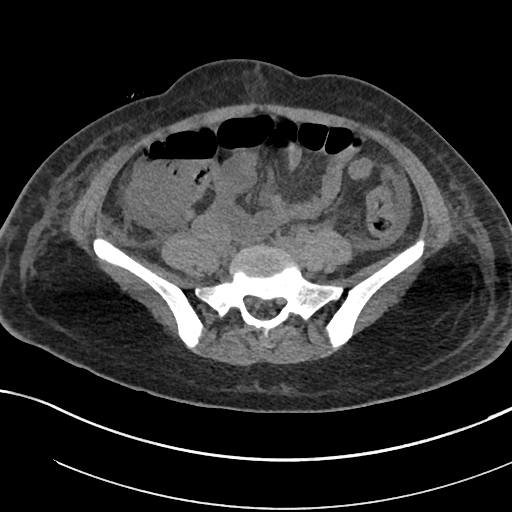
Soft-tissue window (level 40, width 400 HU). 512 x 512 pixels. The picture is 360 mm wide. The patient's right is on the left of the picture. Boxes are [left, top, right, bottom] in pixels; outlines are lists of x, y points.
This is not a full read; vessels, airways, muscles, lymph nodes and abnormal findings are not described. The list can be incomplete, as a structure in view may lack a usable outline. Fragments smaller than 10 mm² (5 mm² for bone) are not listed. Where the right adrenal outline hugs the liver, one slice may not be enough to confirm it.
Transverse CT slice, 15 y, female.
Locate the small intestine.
Outline 252,114 342,126 353,130 364,142 360,152 346,163 337,196 331,205 313,218 291,218 264,238 242,247 224,262 209,246 190,232 177,230 176,226 191,209 198,215 205,212 215,196 210,190 216,164 232,155 217,142 220,123 228,118 with a hole 264,144 275,144 288,153 287,169 290,172 295,170 303,151 324,154 328,161 318,194 299,204 276,194 273,191 276,182 271,178 262,185 258,195 264,208 255,215 244,211 235,199 255,183 256,150.
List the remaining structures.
Large intestine: outline 201,126 214,131 217,145 211,178 203,193 187,211 172,219 157,220 138,214 130,205 128,188 132,168 140,152 161,136; outline 360,157 369,158 374,164 374,170 370,177 361,180 355,180 352,179 349,175 349,166 352,161; outline 374,186 383,186 388,190 393,201 395,213 395,224 392,231 390,234 381,237 376,237 369,232 366,220 367,205 365,196 368,191
Bones: outline 97,239 104,240 147,270 173,284 182,292 201,324 197,342 193,346 189,346 180,337 174,313 160,293 130,270 100,257 94,249 94,242; outline 251,246 273,248 284,253 307,282 320,287 339,287 339,296 321,305 307,318 290,311 277,325 267,329 247,323 237,306 230,306 220,315 197,295 196,290 231,283 234,278 230,267 232,259 with a hole 246,295 265,300 284,297 287,302 275,317 260,320 245,308 243,298; outline 420,241 423,243 421,255 384,282 368,298 357,315 351,335 343,343 334,346 327,326 346,300 348,293 358,284
Skin surface: outline 228,58 260,60 302,76 339,74 372,84 408,106 461,155 510,216 509,347 474,373 408,397 343,411 252,413 188,405 119,385 31,345 1,327 1,221 40,165 63,142 105,114 145,96 163,94 187,72